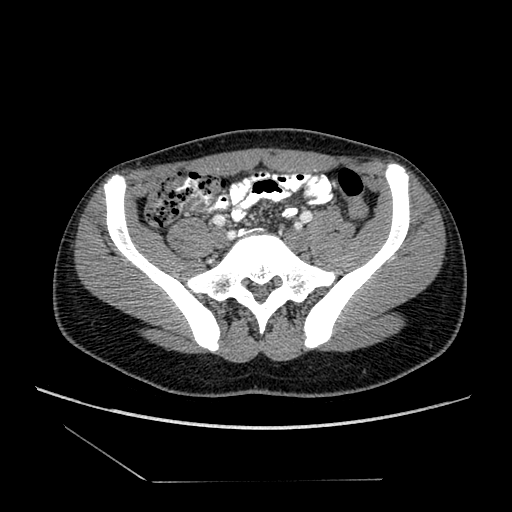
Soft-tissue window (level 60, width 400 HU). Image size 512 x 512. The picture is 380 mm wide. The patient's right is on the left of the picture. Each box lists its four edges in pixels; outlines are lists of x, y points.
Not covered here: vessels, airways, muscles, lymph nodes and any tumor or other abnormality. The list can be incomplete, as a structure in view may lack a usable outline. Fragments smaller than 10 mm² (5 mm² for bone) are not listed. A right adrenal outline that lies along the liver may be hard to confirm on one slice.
Transverse CT slice, male, 15 years old, IV and oral contrast given.
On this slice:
Small intestine: outline (258, 170) (280, 174) (325, 174) (333, 180) (336, 187) (332, 188) (332, 197) (328, 202) (317, 207) (303, 208) (291, 217) (285, 217) (283, 212) (300, 201) (298, 195) (280, 201) (262, 200) (239, 221) (233, 220) (225, 211) (209, 216) (198, 216) (194, 213) (193, 207) (197, 202) (221, 194) (235, 179). Large intestine: outline (182, 169) (194, 169) (212, 176) (222, 177) (225, 179) (226, 185) (215, 194) (195, 201) (168, 226) (159, 229) (150, 227) (143, 221) (141, 213) (146, 198) (154, 189); outline (343, 168) (347, 168) (357, 172) (365, 182) (365, 189) (361, 194) (361, 199) (363, 203) (369, 208) (370, 214) (366, 219) (361, 222) (353, 221) (349, 215) (348, 202) (343, 189) (338, 181) (338, 173). The skeleton is at outline (115, 175) (122, 177) (125, 183) (124, 217) (128, 235) (134, 247) (151, 264) (176, 279) (211, 312) (219, 328) (217, 349) (210, 350) (195, 340) (185, 316) (166, 292) (130, 261) (113, 242) (107, 227) (104, 185); outline (252, 235) (275, 236) (302, 261) (334, 275) (328, 286) (315, 287) (302, 301) (286, 300) (267, 319) (261, 333) (255, 314) (234, 297) (218, 300) (207, 293) (194, 291) (187, 284) (189, 279) (212, 270) (239, 242) with a hole (275, 275) (282, 279) (282, 284) (262, 304) (240, 284) (245, 277) (262, 284); outline (391, 164) (402, 167) (408, 176) (409, 223) (405, 237) (390, 256) (393, 259) (388, 258) (353, 293) (336, 318) (329, 338) (315, 347) (307, 347) (304, 343) (306, 339) (304, 325) (311, 309) (346, 274) (368, 262) (388, 238) (393, 206) (386, 171). Outer skin contour at outline (257, 128) (312, 130) (381, 148) (405, 158) (431, 182) (447, 205) (459, 232) (467, 274) (461, 325) (442, 354) (395, 381) (347, 395) (314, 398) (258, 394) (190, 397) (168, 393) (138, 381) (87, 355) (63, 336) (56, 323) (52, 303) (54, 266) (68, 221) (91, 185) (107, 170) (122, 162) (197, 138).